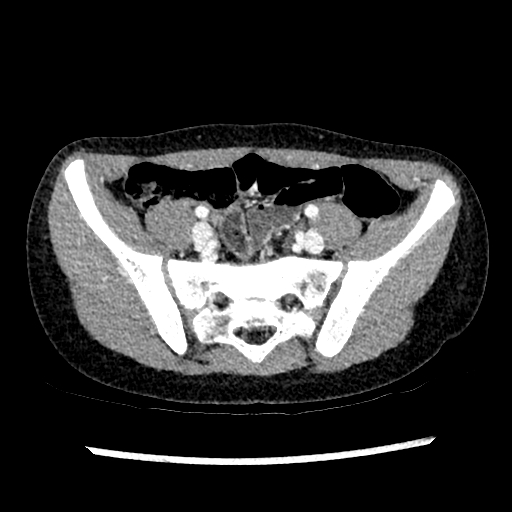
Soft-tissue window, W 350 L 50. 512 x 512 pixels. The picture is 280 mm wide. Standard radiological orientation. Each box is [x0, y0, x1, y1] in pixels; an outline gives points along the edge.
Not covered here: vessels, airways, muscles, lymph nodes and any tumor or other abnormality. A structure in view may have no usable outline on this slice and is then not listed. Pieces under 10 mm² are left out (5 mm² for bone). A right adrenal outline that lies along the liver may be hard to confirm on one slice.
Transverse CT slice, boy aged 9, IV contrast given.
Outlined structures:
| Organ or tissue | Where |
|---|---|
| Small intestine | outline 252,151 287,166 336,166 342,188 336,196 308,203 288,229 275,232 256,252 241,258 222,243 218,217 232,209 240,198 232,162; about 21.9 cm² on this slice |
| Large intestine | outline 143,160 152,160 181,169 229,166 235,174 237,202 221,213 216,213 201,203 189,204 178,200 168,200 149,209 140,209 125,194 122,182 127,168; outline 302,218 304,219 305,227 299,228 295,231 293,234 291,246 286,251 282,247 282,245 291,228 298,223; outline 352,162 360,163 373,169 399,193 401,206 396,213 370,222 364,222 358,219 343,204 341,200 343,177 339,166; about 22.4 cm² on this slice |
| Skeleton | outline 75,160 82,161 95,206 112,233 134,251 161,258 164,281 181,319 185,337 183,352 175,351 160,335 129,273 81,215 65,177 67,167; outline 288,257 339,262 342,267 319,305 307,308 294,293 285,293 274,301 275,306 284,312 304,313 313,321 313,332 308,338 280,341 259,361 250,359 230,343 205,343 199,339 193,321 200,309 186,307 180,302 167,267 170,260 254,266 with a hole 216,291 231,298 229,307 211,310 203,306 with a hole 241,325 273,325 276,332 264,344 254,346 233,334 232,331; outline 439,180 452,192 452,205 388,270 363,305 340,350 331,356 321,353 316,347 318,335 340,290 348,263 373,260 400,243 422,215 434,185 |
| Outer skin contour | outline 214,123 304,124 367,140 425,148 452,161 475,191 487,229 487,277 481,301 469,324 425,364 402,379 361,395 310,404 203,406 171,403 108,387 70,366 46,336 28,283 28,215 45,169 61,149 77,140 100,136 143,136 |